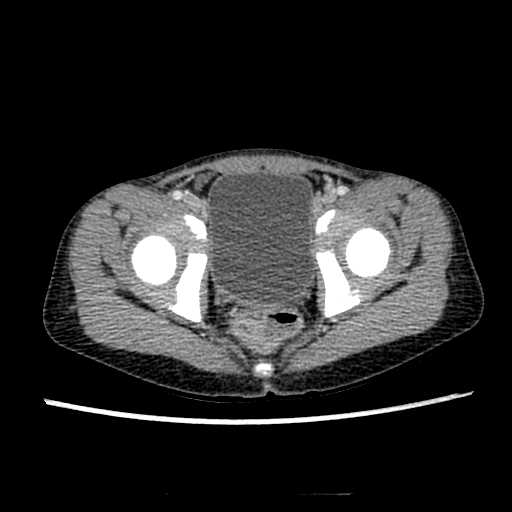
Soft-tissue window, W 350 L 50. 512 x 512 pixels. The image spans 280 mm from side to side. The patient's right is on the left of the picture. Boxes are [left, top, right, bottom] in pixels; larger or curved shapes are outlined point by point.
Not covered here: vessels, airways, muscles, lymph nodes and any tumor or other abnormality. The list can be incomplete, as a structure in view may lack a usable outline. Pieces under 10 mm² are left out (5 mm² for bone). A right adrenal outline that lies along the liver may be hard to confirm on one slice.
Transverse CT slice, 8-year-old male, IV and oral contrast given.
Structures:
- Urinary bladder: outline 248,173 301,176 309,184 312,197 312,280 307,289 296,295 251,303 227,294 214,280 210,192 220,177
- Rectum: outline 268,304 283,304 295,308 301,316 303,325 277,349 265,355 251,352 241,344 230,327 229,314 236,307 254,307
- Right femoral head: [133, 237, 174, 281]
- Left femoral head: [347, 230, 388, 275]
- Other bones: outline 189,254 205,254 207,257 202,278 200,280 198,296 200,310 199,321 188,319 174,312 171,308 177,302 177,292 175,288 181,275 187,267 187,259; [185, 215, 206, 239]; [257, 364, 269, 370]; [316, 210, 334, 232]; outline 317,252 323,254 326,252 331,252 335,256 335,260 347,280 349,288 348,294 350,296 358,297 359,302 357,304 330,316 325,314 324,308 326,292 321,270 316,258
- Skin surface: outline 261,147 294,150 361,168 401,174 441,194 459,219 479,277 483,308 478,321 466,332 435,349 360,383 328,392 253,400 205,397 160,387 78,355 51,338 44,325 43,309 56,251 68,222 87,200 119,182 153,174 194,158 226,150